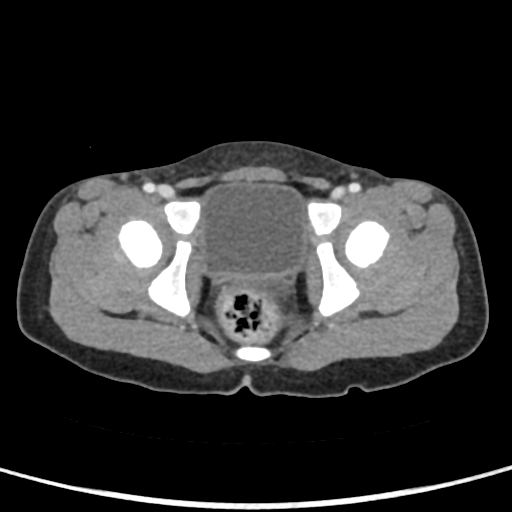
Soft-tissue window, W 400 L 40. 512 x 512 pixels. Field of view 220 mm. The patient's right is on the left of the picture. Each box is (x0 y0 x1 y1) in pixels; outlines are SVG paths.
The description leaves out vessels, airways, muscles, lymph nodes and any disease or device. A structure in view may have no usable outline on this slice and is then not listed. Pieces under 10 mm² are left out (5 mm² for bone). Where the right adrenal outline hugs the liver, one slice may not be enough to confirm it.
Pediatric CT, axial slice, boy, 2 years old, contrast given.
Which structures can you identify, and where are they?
Right femoral head: (112 219 161 268)
Urinary bladder: outline M232 183L278 184L299 194L306 218L308 243L305 263L298 271L269 280L216 278L206 272L203 262V201L212 188Z
Rectum: outline M237 281L263 284L279 307L282 322L270 342L247 346L233 341L222 330L216 317V304L223 290L229 284Z
Left femoral head: (345 220 389 268)
Other bones: outline M179 241L188 242L190 245L184 275L185 293L189 304V311L185 315H179L158 304L150 297L148 291L151 283L173 261L176 254L177 243Z; (164 201 199 234); (237 347 269 360); (308 203 340 234); outline M325 242H329L331 244L335 260L355 282V286L359 292L353 301L329 315H323L319 309L324 289V281L317 247L321 243Z
Outer skin contour: outline M248 140L298 146L384 174L420 180L448 194L470 222L483 267L488 320L478 345L453 363L386 389L353 391L328 397L247 392L184 394L157 391L97 375L39 345L24 332L18 320L16 303L20 269L34 225L54 195L85 178L158 166L218 144Z